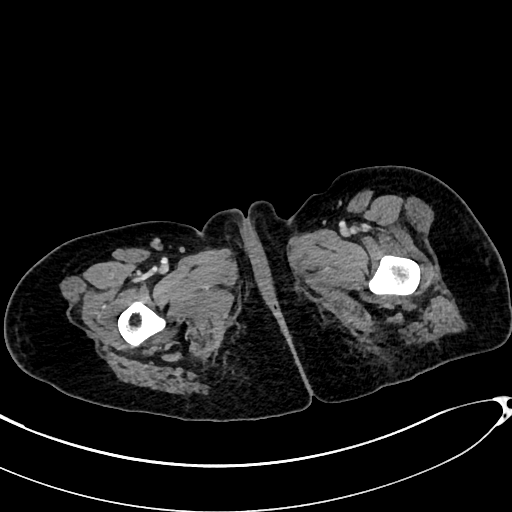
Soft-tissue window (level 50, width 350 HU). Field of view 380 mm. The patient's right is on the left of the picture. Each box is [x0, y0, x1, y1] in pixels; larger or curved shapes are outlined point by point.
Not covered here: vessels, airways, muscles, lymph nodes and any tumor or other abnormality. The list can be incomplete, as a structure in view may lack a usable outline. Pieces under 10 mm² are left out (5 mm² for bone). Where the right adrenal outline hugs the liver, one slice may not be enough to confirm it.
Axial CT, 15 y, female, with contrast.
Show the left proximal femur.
Outline 386,255 406,258 414,261 419,266 419,281 414,291 406,295 396,295 387,293 376,294 370,290 369,282 376,273 381,259.
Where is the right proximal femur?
Outline 137,301 141,302 161,318 165,322 165,325 146,338 139,345 133,346 121,335 117,322 119,316 131,304.
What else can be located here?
- Outer skin contour: outline 373,166 404,166 426,172 451,188 468,206 495,246 510,279 510,339 489,351 444,363 358,399 314,401 294,413 255,421 196,422 104,407 66,395 29,375 8,351 2,336 2,319 14,289 28,270 65,242 140,222 159,220 197,227 221,211 242,210 256,202 265,202 279,214 288,216 342,174